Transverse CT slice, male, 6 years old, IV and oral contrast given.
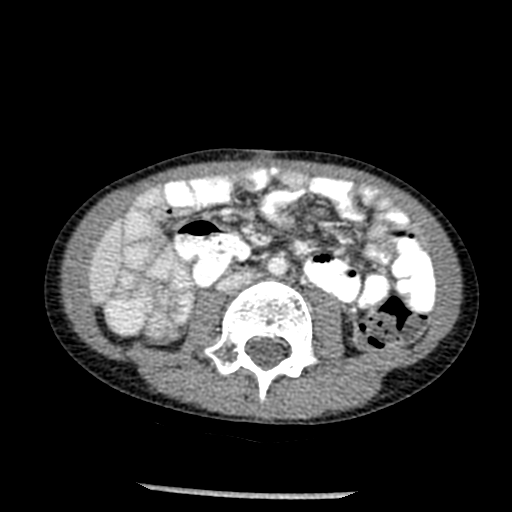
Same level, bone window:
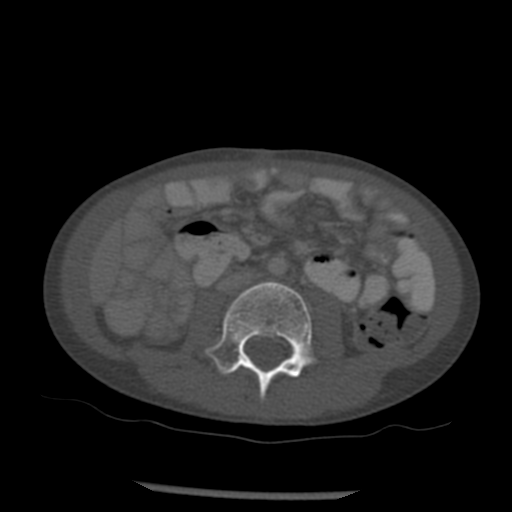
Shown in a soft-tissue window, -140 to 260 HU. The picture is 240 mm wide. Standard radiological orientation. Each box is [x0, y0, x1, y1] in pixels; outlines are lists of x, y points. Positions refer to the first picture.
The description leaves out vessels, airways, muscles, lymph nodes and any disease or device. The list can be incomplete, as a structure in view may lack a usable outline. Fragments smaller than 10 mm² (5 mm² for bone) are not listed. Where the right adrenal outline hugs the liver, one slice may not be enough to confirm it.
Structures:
Liver: [87, 216, 122, 305]
Small intestine: outline 256,165 290,167 375,186 385,190 392,201 373,212 364,222 352,223 338,216 330,199 310,193 286,207 297,224 291,229 283,229 258,212 262,194 288,188 279,179 258,191 235,187 230,203 183,212 163,227 163,233 171,239 175,253 187,265 195,288 183,333 174,341 160,344 146,340 140,333 118,336 111,332 104,320 103,307 120,277 124,219 136,197 161,182 208,177
Large intestine: outline 201,218 215,218 233,227 250,247 250,256 246,262 232,261 217,282 206,288 201,288 192,275 198,258 192,257 183,261 174,244 174,234 184,222; outline 393,207 406,211 431,258 436,277 435,304 433,311 427,314 429,320 425,329 413,342 394,349 368,351 361,349 353,337 357,317 368,308 342,301 315,285 305,276 304,264 310,253 329,250 365,271 385,274 384,266 365,259 361,253 375,215 with a hole 392,289 399,292 411,310 393,293 376,303
Skeleton: outline 267,281 286,285 302,297 310,316 310,346 315,361 304,366 297,377 277,374 270,381 262,400 257,376 251,370 240,366 223,374 205,350 221,338 222,323 231,303 248,289 with a hole 254,335 280,336 290,344 292,353 275,367 264,370 244,351 245,342
Outer skin contour: outline 216,148 309,150 347,156 396,176 425,196 461,238 477,278 475,324 452,364 429,385 389,407 324,425 264,425 189,415 131,397 84,369 56,337 45,307 45,271 59,232 81,204 119,178 168,158